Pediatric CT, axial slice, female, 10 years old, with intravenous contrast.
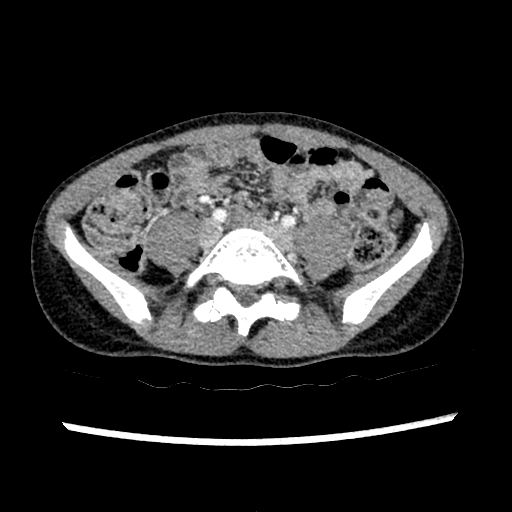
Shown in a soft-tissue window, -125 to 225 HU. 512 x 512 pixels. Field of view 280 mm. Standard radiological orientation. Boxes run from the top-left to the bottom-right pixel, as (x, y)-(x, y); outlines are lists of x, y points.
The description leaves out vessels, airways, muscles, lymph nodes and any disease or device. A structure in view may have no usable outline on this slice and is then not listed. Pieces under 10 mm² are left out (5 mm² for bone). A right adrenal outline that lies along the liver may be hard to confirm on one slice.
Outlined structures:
Large intestine: outline (155, 167) (164, 168) (169, 173) (171, 195) (164, 205) (155, 209) (140, 232) (145, 245) (145, 266) (141, 274) (132, 275) (119, 268) (112, 254) (100, 251) (87, 241) (81, 219) (87, 205) (115, 176) (132, 168) (145, 177); (348, 203)-(397, 271); 24.5 cm². Small intestine at outline (257, 133) (313, 146) (334, 146) (342, 157) (350, 158) (365, 168) (374, 168) (403, 206) (404, 223) (396, 230) (390, 222) (388, 210) (370, 201) (352, 234) (343, 223) (329, 216) (304, 220) (295, 205) (287, 211) (274, 208) (241, 227) (230, 229) (227, 222) (228, 198) (225, 196) (200, 195) (197, 201) (202, 210) (199, 213) (171, 202) (174, 185) (166, 160) (172, 154) (191, 145) (224, 143); 44.7 cm². Bones: outline (67, 227) (71, 230) (78, 243) (98, 263) (142, 294) (146, 302) (150, 319) (143, 318) (140, 322) (131, 320) (124, 313) (109, 290) (90, 272) (69, 256) (65, 249) (64, 242); outline (243, 228) (262, 232) (269, 238) (292, 267) (299, 281) (289, 276) (278, 275) (256, 284) (241, 284) (225, 279) (217, 272) (208, 272) (189, 285) (190, 275) (216, 245) (229, 233); outline (219, 288) (225, 288) (244, 308) (253, 305) (264, 295) (269, 293) (273, 295) (276, 303) (281, 301) (284, 303) (297, 304) (298, 311) (296, 316) (292, 319) (284, 318) (280, 320) (270, 316) (259, 317) (250, 324) (247, 333) (242, 335) (238, 332) (238, 320) (233, 314) (227, 313) (214, 321) (201, 321) (194, 314) (194, 311) (201, 304) (213, 299) (213, 295); outline (424, 223) (427, 224) (431, 240) (432, 251) (429, 255) (393, 282) (377, 299) (362, 321) (358, 323) (343, 321) (343, 308) (347, 297) (395, 265) (413, 245). The skin surface is at outline (261, 111) (302, 114) (347, 128) (406, 159) (437, 185) (453, 211) (463, 245) (459, 293) (442, 327) (421, 345) (396, 355) (335, 358) (286, 368) (201, 365) (162, 357) (112, 357) (81, 349) (61, 336) (40, 307) (30, 261) (36, 220) (54, 189) (89, 162) (160, 128) (206, 114).